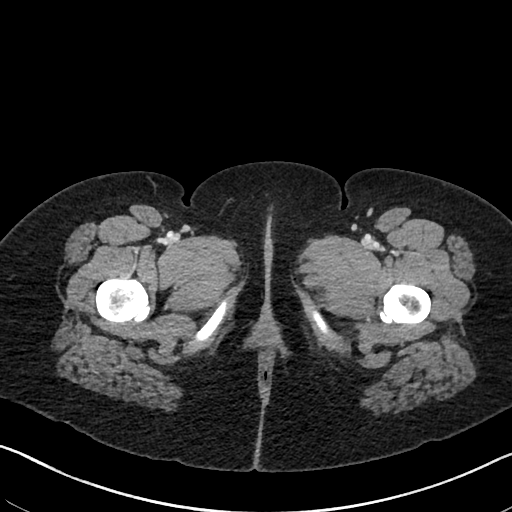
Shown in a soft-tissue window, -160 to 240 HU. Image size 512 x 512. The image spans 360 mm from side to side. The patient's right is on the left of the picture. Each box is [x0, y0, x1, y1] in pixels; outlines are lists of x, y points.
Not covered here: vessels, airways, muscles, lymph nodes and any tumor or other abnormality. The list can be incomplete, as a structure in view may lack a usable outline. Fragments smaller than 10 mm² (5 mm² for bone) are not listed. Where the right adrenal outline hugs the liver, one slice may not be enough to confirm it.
Axial CT, 9 y, female, with contrast.
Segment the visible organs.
| Label | Position |
|---|---|
| Right proximal femur | [96, 279, 150, 322] |
| Left proximal femur | [379, 284, 430, 323] |
| Other bones | outline 223,302 225,302 225,309 221,319 215,328 206,338 198,339 198,332; [314, 313, 325, 331] |
| Outer skin contour | outline 266,161 305,164 338,180 373,168 416,172 464,188 511,219 510,411 448,439 364,465 309,473 230,473 194,469 171,461 155,461 122,453 97,443 64,423 0,398 0,239 22,218 61,190 95,176 131,171 154,172 172,178 186,190 192,190 227,168 |